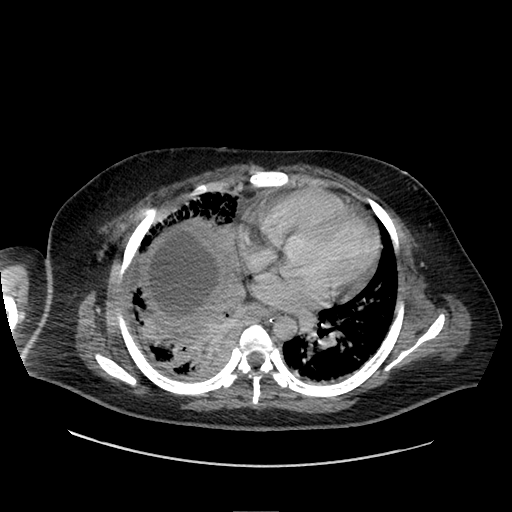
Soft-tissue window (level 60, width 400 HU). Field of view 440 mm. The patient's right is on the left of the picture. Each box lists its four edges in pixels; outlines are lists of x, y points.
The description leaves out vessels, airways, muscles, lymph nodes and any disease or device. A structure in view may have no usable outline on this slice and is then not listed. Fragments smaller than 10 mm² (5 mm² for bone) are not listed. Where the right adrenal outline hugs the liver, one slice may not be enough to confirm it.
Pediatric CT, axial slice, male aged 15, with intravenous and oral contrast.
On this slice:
Liver: outline (178, 225) (188, 225) (205, 234) (219, 252) (227, 271) (217, 300) (203, 316) (185, 327) (170, 327) (161, 322) (147, 304) (143, 263) (154, 240) (162, 232); about 48.7 cm² on this slice
Right lung: outline (206, 194) (218, 194) (225, 198) (225, 201) (219, 207) (224, 208) (226, 210) (228, 208) (225, 205) (229, 201) (228, 199) (230, 198) (234, 200) (234, 211) (227, 216) (221, 213) (219, 210) (213, 211) (209, 209) (207, 213) (203, 213) (203, 209) (199, 206) (199, 210) (195, 212) (192, 205) (198, 202) (201, 203) (202, 197); about 4.4 cm² on this slice
Heart: outline (283, 186) (317, 187) (351, 198) (369, 212) (379, 238) (377, 264) (367, 283) (347, 300) (303, 316) (267, 306) (251, 294) (250, 277) (244, 270) (237, 242) (237, 224) (244, 206) (258, 194); about 109.4 cm² on this slice
Spinal canal: left=248, top=352, right=263, bottom=366
Esophagus: left=262, top=312, right=278, bottom=326; about 1.4 cm² on this slice
Left lung: outline (382, 230) (391, 241) (397, 272) (395, 304) (383, 339) (357, 368) (342, 375) (316, 379) (302, 374) (286, 362) (284, 343) (300, 338) (305, 343) (301, 349) (305, 353) (302, 358) (304, 363) (315, 353) (342, 343) (344, 334) (336, 324) (322, 321) (320, 312) (348, 302) (368, 284) (376, 272) (384, 247); about 45.9 cm² on this slice
Skeleton: outline (98, 354) (114, 362) (130, 375) (135, 380) (135, 383) (131, 384) (109, 374) (102, 368) (96, 359) (96, 355); outline (401, 306) (401, 327) (384, 360) (359, 385) (334, 396) (311, 396) (287, 385) (283, 387) (273, 376) (279, 371) (271, 359) (271, 369) (266, 372) (260, 369) (265, 355) (257, 349) (246, 356) (249, 370) (244, 373) (236, 365) (231, 372) (235, 378) (226, 387) (221, 385) (199, 394) (169, 391) (153, 382) (138, 367) (128, 350) (119, 323) (120, 316) (145, 360) (159, 374) (174, 381) (196, 383) (213, 377) (229, 361) (232, 350) (240, 347) (242, 333) (249, 327) (258, 325) (268, 335) (272, 347) (277, 349) (290, 373) (306, 384) (323, 386) (337, 384) (351, 377) (377, 353); outline (147, 210) (155, 211) (154, 220) (143, 235) (129, 263) (123, 272) (120, 273) (127, 243) (136, 228) (146, 216) (145, 212); left=197, top=186, right=206, bottom=192; left=250, top=172, right=287, bottom=186; left=252, top=376, right=260, bottom=403; outline (369, 200) (373, 201) (381, 207) (392, 221) (397, 234) (397, 245) (387, 228) (376, 215); outline (442, 314) (444, 317) (443, 325) (434, 337) (423, 341) (389, 369) (387, 370) (385, 368) (395, 360) (403, 351) (411, 348)
Outer skin contour: outline (178, 146) (339, 150) (381, 160) (410, 174) (443, 211) (499, 312) (499, 333) (477, 382) (368, 425) (295, 431) (226, 431) (130, 417) (34, 377) (22, 360) (2, 300) (1, 248) (28, 246) (42, 249) (59, 209) (93, 177) (138, 152)